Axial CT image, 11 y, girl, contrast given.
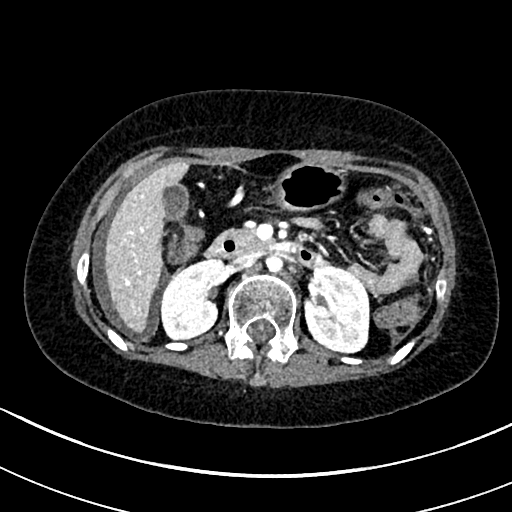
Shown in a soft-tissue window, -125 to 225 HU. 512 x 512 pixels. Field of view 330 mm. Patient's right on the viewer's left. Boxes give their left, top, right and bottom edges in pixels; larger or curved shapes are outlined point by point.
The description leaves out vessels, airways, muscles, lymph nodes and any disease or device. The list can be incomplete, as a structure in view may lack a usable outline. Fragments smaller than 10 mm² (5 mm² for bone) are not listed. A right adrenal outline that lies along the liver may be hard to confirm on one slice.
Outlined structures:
| Organ or tissue | Where |
|---|---|
| Liver | outline (175, 162) (186, 163) (188, 167) (180, 179) (164, 184) (159, 191) (162, 269) (149, 301) (145, 326) (139, 332) (123, 320) (110, 295) (105, 269) (108, 233) (116, 211) (129, 192) (156, 170); about 29.4 cm² on this slice |
| Gallbladder | left=160, top=183, right=188, bottom=220; about 3.7 cm² on this slice |
| Right kidney | outline (209, 259) (219, 259) (224, 265) (223, 271) (206, 288) (206, 298) (216, 306) (217, 317) (203, 333) (182, 340) (173, 339) (166, 333) (162, 324) (161, 308) (164, 291) (170, 281) (182, 270); about 14.7 cm² on this slice |
| Large intestine | left=167, top=225, right=204, bottom=264; left=357, top=187, right=406, bottom=208; left=373, top=294, right=418, bottom=329; about 12.7 cm² on this slice |
| Duodenum | left=203, top=228, right=238, bottom=259; outline (276, 242) (295, 242) (300, 244) (312, 252) (319, 254) (322, 258) (321, 263) (314, 267) (308, 267) (303, 265) (298, 260) (299, 252) (297, 248) (294, 246) (290, 246) (286, 251) (269, 250) (267, 248); about 5.5 cm² on this slice |
| Pancreas | outline (251, 228) (255, 230) (255, 236) (259, 240) (265, 241) (272, 238) (274, 240) (266, 247) (242, 255) (240, 254) (238, 241) (234, 236) (234, 231) (236, 229); about 2.6 cm² on this slice |
| Spinal canal | left=249, top=320, right=272, bottom=341 |
| Stomach | outline (300, 162) (322, 164) (339, 172) (344, 177) (347, 185) (345, 195) (335, 203) (306, 212) (289, 211) (276, 205) (272, 200) (272, 186) (275, 180) (283, 171); about 12.3 cm² on this slice |
| Small intestine | left=290, top=216, right=323, bottom=228; outline (374, 214) (381, 214) (389, 220) (399, 219) (404, 221) (407, 224) (405, 233) (417, 243) (423, 254) (418, 269) (418, 278) (415, 282) (382, 294) (372, 293) (361, 279) (349, 269) (350, 265) (359, 264) (370, 272) (381, 276) (390, 262) (397, 263) (399, 261) (390, 257) (384, 237) (375, 238) (368, 233) (368, 222); about 13.8 cm² on this slice |
| Left kidney | outline (322, 267) (346, 270) (361, 283) (367, 293) (368, 336) (366, 344) (358, 351) (343, 353) (329, 349) (315, 340) (308, 330) (304, 311) (306, 298) (315, 304) (328, 306) (314, 277) (314, 271); about 17.9 cm² on this slice |
| Skeleton | left=77, top=253, right=88, bottom=283; left=108, top=330, right=126, bottom=350; left=166, top=342, right=186, bottom=350; outline (256, 275) (278, 278) (290, 288) (295, 298) (295, 313) (291, 327) (297, 347) (284, 362) (273, 360) (268, 355) (272, 348) (269, 341) (276, 334) (276, 329) (265, 317) (251, 321) (246, 328) (251, 340) (244, 345) (251, 351) (252, 357) (232, 359) (228, 356) (225, 336) (230, 328) (231, 293) (244, 279); left=342, top=358, right=360, bottom=363; left=391, top=343, right=413, bottom=363; left=436, top=280, right=445, bottom=296 |
| Outer skin contour | outline (219, 89) (291, 90) (370, 100) (414, 118) (448, 148) (467, 180) (483, 221) (499, 290) (499, 319) (493, 346) (482, 366) (469, 379) (437, 397) (364, 421) (299, 429) (226, 427) (172, 419) (132, 407) (74, 380) (43, 353) (26, 317) (24, 273) (34, 232) (52, 196) (87, 151) (128, 114) (169, 96) |